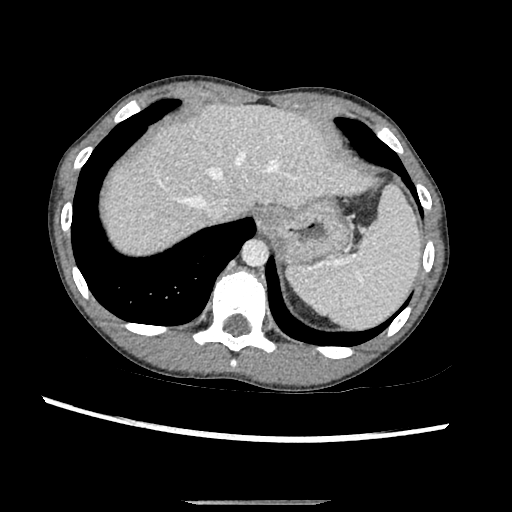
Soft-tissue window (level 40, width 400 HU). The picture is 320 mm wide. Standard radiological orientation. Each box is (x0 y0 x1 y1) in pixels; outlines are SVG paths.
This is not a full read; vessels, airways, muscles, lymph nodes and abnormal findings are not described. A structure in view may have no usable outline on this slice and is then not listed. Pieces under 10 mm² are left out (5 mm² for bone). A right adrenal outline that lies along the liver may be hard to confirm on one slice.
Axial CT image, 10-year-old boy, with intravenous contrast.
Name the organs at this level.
Spinal canal, right lung, left lung, esophagus, liver, spleen and stomach.
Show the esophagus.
At (255 207 285 236); 2.9 cm².
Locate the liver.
Outline M211 104L265 105L309 118L319 126L341 162L375 178L377 182L355 195L325 194L297 206L258 203L239 216L204 225L152 253L135 255L122 250L111 238L103 213L104 191L110 174L117 165L138 154L159 128L193 116Z; 94.2 cm².
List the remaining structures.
- Spinal canal: (224 313 249 335)
- Right lung: outline M161 100L178 103L150 123L107 168L101 180L97 192V219L109 247L126 258H149L163 254L205 228L245 218L251 219L255 225V232L218 273L203 308L192 319L175 325L129 321L107 309L90 290L72 248V209L82 167L116 126Z; 56.8 cm²
- Left lung: outline M271 259L275 265V273L277 275L283 305L286 310L304 326L320 332H363L383 324H385V327L376 335L355 345H319L291 337L280 328L270 309L266 265Z; outline M339 118H348L364 124L379 140L390 148L397 155L399 161L405 169L414 189L413 192L404 182L402 177L395 171L362 156L352 144L350 138L338 126L336 120Z; 15.0 cm²
- Spleen: outline M390 183L400 189L415 217L421 246L419 268L407 294L390 314L372 327L349 329L319 313L305 301L289 283L285 269L290 265L329 266L352 261L360 251L366 230L378 217L382 191Z; 38.5 cm²
- Stomach: outline M326 196H331L336 200L345 217L350 233L347 245L341 251L316 261L285 264L280 254L277 236L286 224V210L301 208Z; 14.3 cm²
- Bones: (61 202 71 230); outline M75 267L81 274L87 286L88 296L86 298L82 295L73 279L72 270Z; (74 147 91 168); outline M131 101H135L139 110L120 121H115L114 118L116 114L126 104Z; (126 323 165 335); outline M239 271L252 275L263 287L265 310L260 330L263 336L274 345V349L269 352L250 345L233 350L219 341H205L200 344L193 337L195 334L207 330L213 323L212 304L216 284L224 276Z with a hole M237 312L248 319L252 330L249 334L233 337L221 328L222 322L229 315Z; (231 360 235 365); (318 346 352 358); outline M383 128H387L395 136L402 147L403 151L401 153L394 150L378 136V132Z; outline M408 307L410 309V312L404 324L395 333L388 335L389 327L394 319Z; (417 184 431 208); (422 242 434 271)
- Skin surface: outline M188 74L222 78L258 90L318 86L357 96L397 126L436 185L445 209L449 243L443 280L412 331L389 353L355 377L316 391L284 393L233 380L160 375L140 367L116 350L90 324L69 296L58 271L48 229L50 191L60 160L125 95L151 82Z